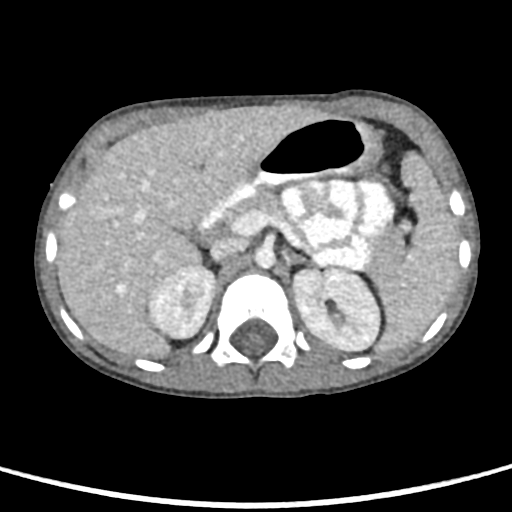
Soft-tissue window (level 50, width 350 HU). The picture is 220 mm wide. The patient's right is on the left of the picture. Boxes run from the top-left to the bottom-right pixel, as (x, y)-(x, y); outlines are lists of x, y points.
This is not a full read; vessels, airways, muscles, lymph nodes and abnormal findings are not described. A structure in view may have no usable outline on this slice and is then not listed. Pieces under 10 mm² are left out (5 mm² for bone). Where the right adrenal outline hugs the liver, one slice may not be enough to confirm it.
Axial CT image, 2 y, boy, with contrast.
Anatomy:
Spinal canal: (236, 321)-(274, 357)
Liver: outline (270, 106) (307, 107) (319, 113) (286, 131) (254, 164) (249, 176) (215, 201) (195, 227) (176, 229) (179, 237) (199, 251) (201, 260) (162, 279) (147, 302) (147, 315) (170, 345) (171, 356) (133, 355) (116, 351) (95, 340) (77, 321) (62, 293) (58, 246) (62, 220) (103, 155) (121, 139) (161, 124) (218, 110)
Spleen: outline (410, 149) (423, 158) (451, 214) (457, 238) (456, 266) (447, 293) (428, 324) (409, 340) (376, 351) (374, 346) (382, 337) (386, 324) (386, 310) (371, 272) (374, 268) (395, 267) (400, 262) (410, 250) (411, 235) (418, 222) (408, 201) (414, 189) (405, 186) (400, 175) (402, 159)
Stomach: outline (334, 114) (361, 120) (379, 135) (383, 157) (376, 169) (358, 174) (308, 177) (273, 187) (250, 179) (260, 160) (288, 132) (318, 116)
Pancreas: outline (261, 185) (273, 192) (279, 198) (285, 211) (286, 217) (276, 217) (270, 215) (257, 206) (253, 206) (241, 213) (231, 222) (230, 227) (232, 234) (230, 236) (217, 235) (215, 232) (216, 230) (239, 204) (248, 200) (253, 200) (260, 195); (364, 225)-(404, 270)
Duodenum: outline (246, 181) (253, 182) (257, 186) (257, 194) (253, 197) (243, 199) (237, 203) (208, 235) (205, 235) (200, 232) (199, 227) (207, 211) (229, 194) (239, 184)
Small intestine: outline (363, 178) (377, 180) (384, 185) (395, 208) (393, 219) (382, 233) (370, 238) (370, 255) (362, 264) (363, 272) (334, 266) (321, 269) (313, 258) (311, 247) (290, 223) (280, 191) (305, 180) (357, 182)
Right kidney: outline (190, 266) (201, 266) (211, 272) (214, 278) (213, 296) (197, 331) (190, 337) (174, 338) (163, 332) (154, 323) (150, 315) (149, 302) (153, 291) (159, 284)
Left kidney: outline (328, 268) (340, 269) (359, 277) (377, 305) (380, 315) (377, 332) (373, 342) (363, 349) (346, 351) (328, 343) (314, 335) (300, 316) (293, 289) (295, 274) (306, 269) (323, 272)
Bones: (46, 233)-(56, 261); (59, 193)-(75, 208); (61, 310)-(82, 338); (136, 359)-(163, 371); (194, 333)-(212, 352); outline (255, 274) (269, 278) (281, 288) (287, 301) (293, 332) (296, 336) (301, 332) (308, 346) (308, 349) (304, 349) (293, 339) (295, 356) (288, 367) (279, 360) (263, 359) (275, 346) (279, 337) (276, 330) (258, 316) (243, 321) (228, 338) (230, 345) (248, 360) (246, 363) (232, 361) (220, 365) (212, 357) (220, 340) (218, 317) (228, 287) (239, 278); (343, 357)-(369, 368); (423, 313)-(446, 340); (449, 191)-(464, 214); (459, 241)-(470, 267)
Skin surface: outline (350, 89) (391, 94) (426, 113) (451, 145) (473, 195) (480, 236) (477, 280) (463, 319) (434, 354) (404, 373) (340, 393) (212, 399) (169, 395) (119, 381) (92, 368) (65, 345) (50, 324) (38, 295) (34, 272) (35, 235) (40, 209) (52, 180) (68, 153) (92, 124) (113, 110) (149, 100) (208, 95) (325, 93)